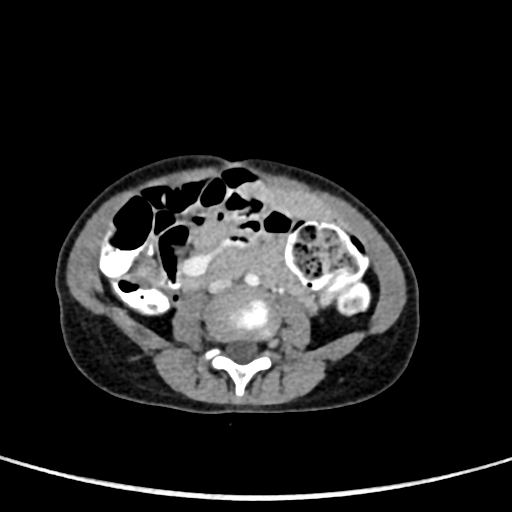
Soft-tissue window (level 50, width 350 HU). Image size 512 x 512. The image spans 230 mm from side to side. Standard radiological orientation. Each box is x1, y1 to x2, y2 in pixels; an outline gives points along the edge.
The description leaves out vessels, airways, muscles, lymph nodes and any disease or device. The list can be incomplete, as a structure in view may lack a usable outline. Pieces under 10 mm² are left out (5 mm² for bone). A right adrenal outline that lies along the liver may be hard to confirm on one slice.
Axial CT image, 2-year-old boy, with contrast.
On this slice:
- Small intestine: outline [235, 165, 246, 166, 273, 182, 312, 194, 346, 222, 342, 226, 318, 218, 298, 218, 283, 240, 283, 263, 313, 296, 317, 304, 314, 315, 287, 288, 267, 283, 255, 272, 248, 272, 238, 279, 215, 279, 200, 292, 174, 305, 166, 288, 134, 274, 135, 265, 152, 257, 156, 247, 156, 211, 138, 190, 154, 184, 200, 178]
- Large intestine: outline [136, 194, 145, 199, 154, 211, 152, 238, 155, 252, 140, 257, 131, 272, 151, 286, 167, 291, 169, 310, 160, 316, 139, 313, 124, 305, 113, 294, 108, 280, 97, 265, 98, 246, 109, 219, 128, 198]; outline [300, 220, 333, 224, 361, 239, 368, 255, 368, 264, 362, 277, 370, 291, 370, 302, 365, 310, 346, 315, 333, 306, 320, 305, 290, 270, 284, 260, 285, 241, 293, 225]
- Bones: outline [212, 351, 216, 351, 221, 356, 240, 365, 248, 364, 259, 358, 267, 358, 269, 361, 269, 365, 266, 368, 260, 369, 255, 372, 245, 384, 243, 391, 239, 394, 236, 391, 236, 384, 230, 374, 225, 369, 214, 366, 211, 358, 208, 356, 208, 354]; x1=240 y1=302 x2=266 y2=327
- Skin surface: outline [184, 154, 207, 154, 232, 162, 273, 160, 310, 170, 345, 188, 383, 222, 412, 266, 419, 300, 415, 346, 405, 369, 392, 384, 368, 399, 330, 409, 209, 414, 123, 399, 101, 389, 80, 371, 66, 348, 60, 324, 55, 275, 62, 244, 80, 214, 110, 184, 141, 166]